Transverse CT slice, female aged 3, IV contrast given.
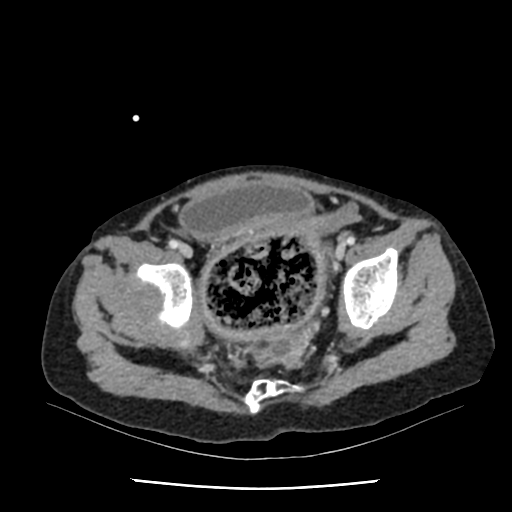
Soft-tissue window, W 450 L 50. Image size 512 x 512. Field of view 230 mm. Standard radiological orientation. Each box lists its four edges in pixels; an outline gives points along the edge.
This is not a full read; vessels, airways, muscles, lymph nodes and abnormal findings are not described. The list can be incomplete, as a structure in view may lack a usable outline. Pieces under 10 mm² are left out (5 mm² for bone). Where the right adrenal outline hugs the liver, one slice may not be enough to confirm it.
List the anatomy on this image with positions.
Urinary bladder: outline (252, 180) (274, 181) (302, 188) (313, 197) (315, 208) (309, 214) (272, 221) (217, 242) (199, 241) (182, 229) (179, 215) (188, 202)
Rectum: outline (301, 226) (307, 227) (319, 240) (325, 259) (325, 292) (315, 313) (294, 330) (258, 340) (229, 340) (212, 332) (202, 315) (198, 294) (200, 276) (209, 259) (226, 246) (253, 234)
Uterus and cervix: left=277, top=217, right=313, bottom=227
Skeleton: outline (172, 263) (178, 264) (187, 273) (192, 298) (189, 317) (177, 328) (166, 322) (162, 322) (159, 318) (164, 308) (165, 294) (162, 293) (157, 285) (143, 281) (137, 275) (138, 268) (143, 264) (164, 265); outline (273, 378) (286, 378) (290, 380) (293, 384) (298, 384) (302, 389) (289, 397) (285, 397) (279, 393) (263, 397) (257, 402) (259, 405) (258, 409) (255, 412) (252, 412) (250, 410) (250, 407) (246, 403) (245, 398) (251, 390) (253, 383) (256, 380) (270, 380); outline (390, 247) (397, 252) (397, 285) (392, 303) (389, 309) (368, 328) (355, 326) (345, 307) (343, 286) (346, 274) (357, 263) (379, 256)
Outer skin contour: outline (260, 164) (292, 166) (345, 180) (401, 199) (433, 216) (469, 265) (489, 316) (492, 346) (478, 377) (462, 389) (374, 425) (333, 432) (287, 433) (261, 441) (223, 444) (199, 443) (120, 425) (82, 409) (59, 394) (49, 383) (42, 365) (46, 317) (60, 278) (98, 228) (119, 212) (190, 178) (223, 168)